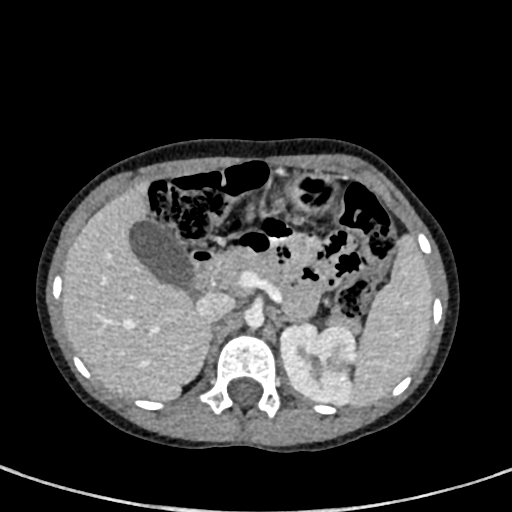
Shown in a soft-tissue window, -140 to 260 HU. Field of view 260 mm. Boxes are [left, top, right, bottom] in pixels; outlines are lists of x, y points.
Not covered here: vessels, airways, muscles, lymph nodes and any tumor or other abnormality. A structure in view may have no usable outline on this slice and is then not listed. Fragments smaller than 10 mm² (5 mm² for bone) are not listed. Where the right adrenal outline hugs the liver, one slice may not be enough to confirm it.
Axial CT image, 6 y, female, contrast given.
On this slice:
[{"structure": "liver", "location": ["outline 141,182 147,183 143,216 127,226 127,245 153,278 184,294 211,329 209,348 201,368 170,401 131,397 100,384 74,350 63,318 62,281 72,243 101,208"]},
{"structure": "gallbladder", "location": ["outline 141,219 150,220 159,225 186,251 193,263 197,282 205,292 202,296 194,300 164,283 153,276 136,258 128,244 127,232 133,222"]},
{"structure": "large intestine", "location": ["outline 252,159 265,160 270,164 270,182 238,199 205,241 186,244 160,223 145,216 148,184 151,181 166,175", "outline 352,180 365,184 378,196 389,212 398,234 393,263 377,287 367,311 358,320 331,311 332,301 339,289 359,276 368,266 358,236 338,225 333,217 344,187"]},
{"structure": "duodenum", "location": ["outline 197,248 205,248 221,255 217,261 217,289 215,291 207,292 198,281 195,264 190,254 190,252 193,249"]},
{"structure": "pancreas", "location": ["outline 235,248 245,249 253,255 259,255 263,257 266,264 266,271 264,273 249,268 243,269 239,273 239,285 243,288 251,290 248,295 240,298 226,294 218,287 217,283 218,263 220,259 226,252", "[326, 314, 361, 335]"]},
{"structure": "small intestine", "location": ["outline 267,215 283,218 294,229 315,233 321,238 339,228 351,232 359,240 367,265 338,288 326,292 313,319 300,320 286,314 282,310 281,291 265,277 268,272 265,258 247,248 235,247 228,238 228,225 237,216 252,223"]},
{"structure": "spinal canal", "location": ["outline 239,377 252,378 256,380 262,387 262,394 260,399 256,404 250,408 245,408 236,403 228,393 228,383 231,380"]},
{"structure": "left kidney", "location": ["outline 300,323 314,325 318,334 326,328 340,326 353,335 356,357 349,371 352,383 348,403 332,405 318,402 297,391 291,384 282,359 280,336 285,328"]},
{"structure": "stomach", "location": ["outline 303,172 325,176 336,184 337,194 333,201 324,210 319,212 309,212 298,207 290,199 288,195 288,187 296,177"]},
{"structure": "spleen", "location": ["outline 407,234 414,238 420,249 431,283 433,313 427,345 414,369 390,391 374,403 353,407 350,404 360,339 375,298 391,280 401,239"]},
{"structure": "bones", "location": ["[53, 277, 61, 297]", "[74, 357, 89, 377]", "[136, 400, 162, 409]", "outline 242,336 261,340 271,352 274,381 276,382 275,390 279,402 271,417 258,405 263,394 262,384 248,375 233,378 227,383 226,391 232,403 219,413 216,413 207,402 200,398 216,382 218,362 224,347 230,341", "[314, 405, 335, 414]", "[393, 377, 410, 395]", "[418, 234, 430, 253]", "[434, 299, 441, 323]"]},
{"structure": "skin surface", "location": ["outline 305,137 343,140 377,155 424,204 447,238 457,271 459,308 451,347 430,389 413,409 395,423 345,445 321,451 277,452 242,446 171,447 130,435 104,420 75,394 60,373 48,350 38,318 38,264 59,214 74,195 99,173 152,148 194,139"]}]